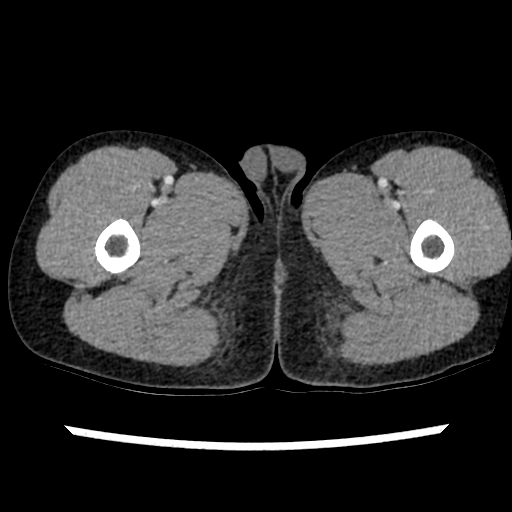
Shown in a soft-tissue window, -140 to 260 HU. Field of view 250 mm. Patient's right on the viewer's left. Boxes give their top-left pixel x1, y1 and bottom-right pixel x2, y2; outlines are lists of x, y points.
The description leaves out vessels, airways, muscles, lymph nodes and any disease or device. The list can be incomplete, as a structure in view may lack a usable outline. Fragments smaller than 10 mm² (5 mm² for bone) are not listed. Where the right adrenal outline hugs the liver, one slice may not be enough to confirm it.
Axial CT, boy aged 8, IV contrast given.
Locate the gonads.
At x1=240 y1=146 x2=267 y2=180; x1=270 y1=146 x2=305 y2=172.
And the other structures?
Bone: x1=95 y1=219 x2=140 y2=272; x1=409 y1=219 x2=454 y2=272
Body surface (skin): outline [111, 130, 136, 130, 170, 136, 199, 148, 231, 168, 247, 151, 261, 144, 288, 146, 310, 164, 318, 165, 353, 144, 396, 132, 436, 131, 467, 140, 481, 149, 493, 164, 510, 210, 510, 300, 495, 342, 485, 355, 464, 365, 425, 379, 373, 388, 312, 386, 272, 373, 255, 383, 234, 389, 160, 389, 91, 375, 37, 355, 18, 335, 8, 306, 6, 283, 14, 240, 34, 192, 54, 160, 78, 140]